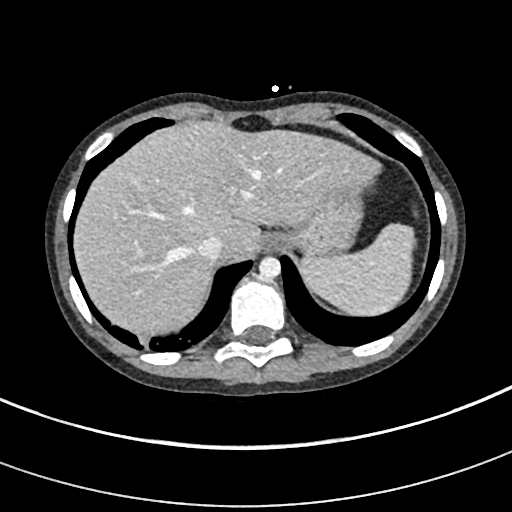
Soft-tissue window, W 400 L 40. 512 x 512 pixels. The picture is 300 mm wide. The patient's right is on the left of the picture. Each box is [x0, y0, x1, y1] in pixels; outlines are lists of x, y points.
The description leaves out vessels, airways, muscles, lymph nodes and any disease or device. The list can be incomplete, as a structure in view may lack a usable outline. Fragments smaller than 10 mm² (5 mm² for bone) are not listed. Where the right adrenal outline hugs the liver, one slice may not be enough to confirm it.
Axial CT, girl, 10 years old, contrast given.
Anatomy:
[{"structure": "right lung", "location": ["outline 150,118 163,118 171,123 146,134 116,157 95,176 89,184 77,210 70,237 69,227 76,200 76,190 86,164 128,127", "outline 72,258 74,260 74,264 79,275 84,292 91,303 112,326 117,326 133,334 141,346 140,348 138,349 132,347 119,340 112,335 95,317 75,277 71,263", "outline 247,261 251,262 251,266 234,286 227,310 215,329 196,343 176,351 158,351 150,346 153,338 177,335 200,313 210,296 214,277 221,268"], "area": "18.1 cm²"},
{"structure": "liver", "location": ["outline 189,121 220,122 246,133 283,129 324,136 366,154 381,163 383,169 364,192 333,191 308,217 293,226 261,225 256,255 218,266 213,272 205,303 191,319 173,331 144,339 113,323 93,302 78,267 74,231 84,198 104,169 150,134"], "area": "130.8 cm²"},
{"structure": "spinal canal", "location": ["[246, 325, 270, 345]"]},
{"structure": "esophagus", "location": ["[260, 231, 286, 252]"], "area": "1.7 cm²"},
{"structure": "left lung", "location": ["outline 343,114 366,118 421,161 439,219 437,262 423,298 398,327 357,345 329,343 295,318 286,302 281,258 291,261 309,297 322,310 345,318 375,318 403,306 418,291 428,264 432,222 424,192 409,167 351,129 339,118"], "area": "22.5 cm²"},
{"structure": "stomach", "location": ["outline 334,192 357,196 363,203 362,222 350,248 343,254 328,256 305,255 296,248 286,248 289,230 306,221 324,199"], "area": "11.7 cm²"},
{"structure": "spleen", "location": ["outline 391,223 413,228 415,237 411,281 394,307 376,315 355,315 320,297 309,287 300,269 302,258 336,257 361,251", "[412, 205, 419, 218]"], "area": "23.4 cm²"},
{"structure": "bones", "location": ["[63, 189, 75, 220]", "outline 71,277 74,279 87,306 91,318 90,322 83,316 78,309 71,295 69,288 69,280", "outline 107,133 111,135 109,142 100,151 91,157 86,158 86,153 89,148 101,136", "[141, 352, 179, 365]", "outline 280,338 287,339 292,348 291,351 285,354 271,357 260,366 253,364 247,358 240,355 227,357 221,361 218,361 215,358 218,351 231,342 238,342 250,347 261,346 264,348", "[232, 282, 283, 334]", "outline 389,336 392,337 392,340 388,346 375,354 358,356 353,351 355,348", "[396, 133, 420, 155]", "outline 440,260 443,261 444,268 442,278 435,293 429,299 428,292 430,283 438,262", "[435, 192, 446, 223]"]},
{"structure": "skin surface", "location": ["outline 304,90 343,92 390,112 414,128 449,171 465,213 465,251 457,284 439,320 418,345 386,369 347,385 308,393 286,392 258,397 176,393 143,385 107,365 66,322 56,300 46,262 44,222 48,201 70,155 103,122 166,94 197,92 236,101 262,101"]}]